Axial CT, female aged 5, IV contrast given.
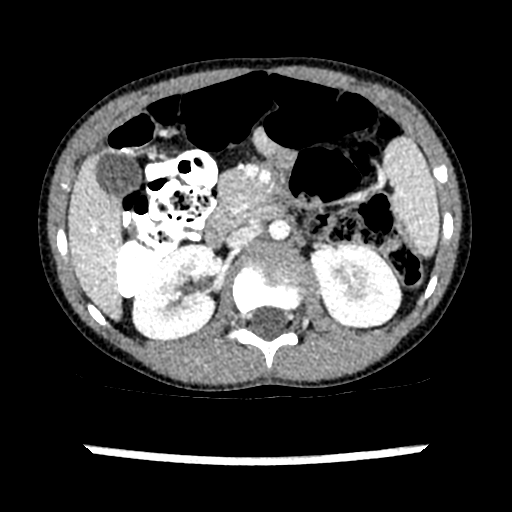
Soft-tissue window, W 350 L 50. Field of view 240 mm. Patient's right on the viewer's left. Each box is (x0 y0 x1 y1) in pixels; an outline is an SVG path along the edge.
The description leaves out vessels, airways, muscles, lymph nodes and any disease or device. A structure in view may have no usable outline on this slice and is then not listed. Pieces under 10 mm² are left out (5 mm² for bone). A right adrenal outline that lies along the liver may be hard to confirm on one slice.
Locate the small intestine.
At (105 110 157 157); outline M259 126L262 127L264 135L273 144L280 148L295 152L287 170L284 184L281 187H279L273 182L272 172L264 164V155L251 143V139Z; about 6.2 cm² on this slice.
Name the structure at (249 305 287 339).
Spinal canal.
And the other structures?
Liver: outline M92 152L95 153L91 168L94 184L101 193L119 203L121 240L115 264L121 300L119 321H114L96 305L81 287L74 272L68 243L70 194L85 158Z; about 13.2 cm² on this slice
Gallbladder: (94 150 141 196); about 3.9 cm² on this slice
Spleen: outline M404 135L415 142L425 158L437 195L438 241L434 253L428 258L417 250L395 207L384 168L385 147L390 141Z; about 9.8 cm² on this slice
Pancreas: (218 169 266 208); about 3.2 cm² on this slice
Duodenum: outline M274 195H280L284 199L289 211L287 215L276 219L239 225L224 236L223 242L219 247L214 248L208 245L204 238L206 222L219 204L231 210L242 211L253 208Z; about 4.2 cm² on this slice
Large intestine: outline M254 69L281 72L361 93L402 127L400 133L383 144L376 178L337 199L331 208L339 209L379 189L387 190L403 230L422 260L424 279L420 286L404 287L385 257L370 245L353 241L325 243L303 235L300 223L304 214L286 188L289 171L298 153L273 142L260 123L245 142L215 155L218 166L216 202L203 223L201 241L178 245L148 272L132 297L122 296L118 280V256L123 239L120 199L141 187L144 163L172 156L184 145L179 128L160 126L144 107L160 97Z; about 73.5 cm² on this slice
Right kidney: outline M190 244L210 248L215 258L211 272L188 287L180 298L184 300L197 293H205L214 302L213 313L204 325L184 337L168 340L147 337L132 322L134 298L148 275L163 259L178 248Z; about 12.6 cm² on this slice
Left kidney: outline M344 244L363 245L373 250L395 276L401 291V302L386 322L367 328H355L340 323L328 312L311 263V255L316 250Z; about 12.7 cm² on this slice
Skeleton: (57 231 67 253); (89 306 104 323); outline M241 329L247 330L266 341L274 340L281 335L287 333L294 334L297 340L294 344H285L280 346L276 350L271 362L268 364L263 352L259 348L248 343H243L235 337H233V332Z; (233 267 298 312); (426 279 435 295); (434 166 447 181); (444 215 453 237)
Outer skin contour: outline M289 57L328 59L372 70L406 88L424 105L453 148L467 186L471 243L465 270L447 308L430 332L401 357L359 380L319 389L259 387L238 391H193L163 384L96 347L78 330L58 303L44 272L38 240V208L46 170L72 125L99 100L127 83L191 62Z